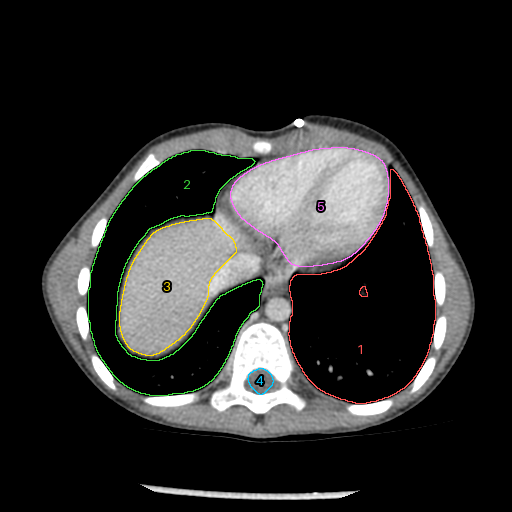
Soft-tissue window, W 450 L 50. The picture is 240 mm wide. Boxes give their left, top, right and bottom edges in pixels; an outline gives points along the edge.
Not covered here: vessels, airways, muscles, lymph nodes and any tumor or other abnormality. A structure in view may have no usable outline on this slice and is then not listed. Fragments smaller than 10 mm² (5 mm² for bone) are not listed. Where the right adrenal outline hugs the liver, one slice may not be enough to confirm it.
Pediatric CT, axial slice, 7 y, girl, with intravenous and oral contrast.
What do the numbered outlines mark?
1: left lung
2: right lung
3: liver
4: spinal canal
5: heart
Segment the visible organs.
Right lung: outline (190, 150) (205, 150) (255, 161) (219, 190) (211, 212) (171, 218) (150, 228) (138, 242) (125, 264) (118, 287) (117, 339) (132, 356) (161, 359) (172, 354) (192, 335) (220, 295) (252, 280) (260, 279) (263, 284) (259, 306) (239, 328) (225, 362) (211, 381) (193, 391) (149, 395) (120, 382) (96, 350) (88, 320) (90, 272) (106, 226) (132, 187) (168, 158)
Liver: outline (202, 218) (214, 220) (233, 239) (236, 252) (211, 278) (207, 299) (184, 335) (153, 355) (133, 351) (122, 337) (119, 311) (126, 277) (134, 258) (156, 230)
Heart: outline (331, 147) (362, 150) (382, 160) (388, 177) (385, 210) (376, 229) (351, 256) (322, 265) (294, 265) (273, 240) (240, 217) (232, 204) (230, 191) (240, 176) (260, 164)
Spinal canal: left=247, top=368, right=273, bottom=394
Esophagus: left=266, top=283, right=282, bottom=295
Left lung: outline (390, 169) (397, 173) (415, 206) (427, 245) (435, 299) (433, 334) (421, 367) (404, 388) (376, 401) (355, 403) (317, 388) (298, 364) (288, 335) (292, 314) (289, 285) (296, 274) (320, 274) (339, 269) (365, 248) (386, 214)
Bones: left=76, top=307, right=88, bottom=338; left=77, top=267, right=89, bottom=294; left=91, top=218, right=106, bottom=246; left=92, top=356, right=114, bottom=388; left=134, top=154, right=158, bottom=179; left=145, top=394, right=194, bottom=406; outline (259, 323) (283, 334) (291, 364) (284, 385) (304, 405) (297, 409) (284, 402) (272, 406) (263, 413) (256, 413) (243, 404) (232, 404) (220, 411) (212, 405) (212, 397) (231, 384) (233, 358) (242, 332) with a hole (257, 367) (267, 369) (284, 385) (277, 391) (261, 395) (245, 390) (243, 381); left=254, top=142, right=270, bottom=151; left=348, top=400, right=391, bottom=415; left=412, top=358, right=435, bottom=391; left=419, top=207, right=433, bottom=245; left=434, top=316, right=446, bottom=348; left=435, top=273, right=445, bottom=304
Skin surface: outline (317, 115) (357, 122) (388, 139) (404, 158) (455, 245) (469, 275) (474, 305) (467, 339) (450, 369) (426, 396) (400, 415) (367, 429) (336, 436) (300, 435) (270, 441) (247, 441) (169, 427) (145, 419) (120, 405) (77, 364) (48, 313) (42, 278) (46, 264) (60, 241) (132, 157) (162, 134) (205, 123) (267, 130)